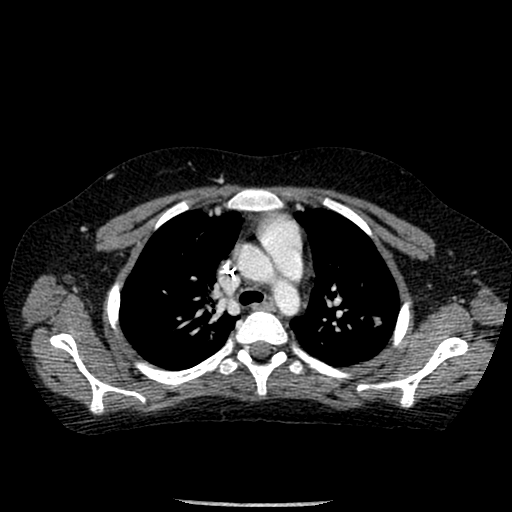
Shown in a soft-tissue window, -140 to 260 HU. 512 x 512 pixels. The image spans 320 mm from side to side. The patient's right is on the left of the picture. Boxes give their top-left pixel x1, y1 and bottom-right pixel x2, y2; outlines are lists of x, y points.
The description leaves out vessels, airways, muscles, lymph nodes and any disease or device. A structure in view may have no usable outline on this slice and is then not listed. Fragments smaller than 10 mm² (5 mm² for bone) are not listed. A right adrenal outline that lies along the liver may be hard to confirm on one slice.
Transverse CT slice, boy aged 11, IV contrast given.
Structures:
Right lung: outline [194, 210, 208, 218, 238, 214, 241, 224, 232, 246, 217, 262, 213, 280, 208, 273, 205, 290, 191, 298, 192, 302, 202, 300, 202, 305, 190, 317, 185, 318, 182, 313, 176, 315, 177, 324, 171, 331, 181, 330, 205, 317, 189, 329, 187, 335, 191, 339, 206, 329, 207, 343, 214, 340, 216, 333, 211, 326, 223, 316, 233, 318, 233, 326, 217, 349, 208, 352, 204, 347, 203, 354, 192, 365, 187, 367, 180, 363, 178, 368, 164, 367, 147, 359, 126, 336, 120, 322, 122, 291, 148, 241, 167, 222] with a hole [193, 273, 198, 277, 195, 284, 187, 280] with a hole [155, 283, 170, 294, 165, 296, 154, 285]; about 45.7 cm² on this slice. Spinal canal at x1=251 y1=342 x2=271 y2=358. Esophagus at x1=257 y1=301 x2=276 y2=312. The left lung is at outline [314, 210, 332, 212, 356, 226, 371, 241, 397, 291, 397, 314, 383, 346, 369, 358, 346, 365, 333, 365, 320, 353, 310, 352, 290, 324, 307, 313, 316, 284, 310, 238, 295, 215] with a hole [335, 280, 344, 298, 342, 305, 350, 309, 340, 319, 342, 331, 339, 334, 333, 331, 329, 322, 334, 310, 327, 309, 321, 297, 324, 293, 331, 294, 329, 286] with a hole [366, 309, 368, 315, 383, 318, 384, 323, 377, 330, 367, 318, 362, 322, 359, 320] with a hole [324, 316, 329, 319, 319, 335, 315, 330]; about 39.9 cm² on this slice. Skeleton at outline [62, 333, 68, 334, 72, 337, 75, 342, 79, 358, 87, 371, 92, 376, 102, 383, 113, 388, 130, 392, 136, 392, 141, 395, 144, 398, 144, 400, 142, 401, 133, 395, 108, 390, 105, 391, 101, 396, 103, 406, 102, 409, 93, 411, 91, 409, 93, 393, 92, 386, 89, 380, 79, 369, 73, 356, 69, 352, 62, 348, 52, 345, 50, 342, 50, 339, 53, 336]; x1=107 y1=285 x2=119 y2=326; outline [230, 340, 232, 343, 231, 350, 220, 360, 219, 363, 213, 369, 207, 370, 200, 375, 179, 384, 166, 384, 152, 379, 145, 374, 139, 367, 141, 364, 146, 364, 154, 370, 159, 370, 163, 372, 179, 372, 187, 370, 196, 366, 220, 351]; outline [182, 202, 186, 204, 186, 209, 173, 215, 157, 227, 156, 226, 158, 220, 168, 210]; x1=220 y1=359 x2=236 y2=374; x1=228 y1=190 x2=281 y2=210; x1=236 y1=312 x2=286 y2=343; outline [241, 350, 245, 350, 248, 353, 251, 359, 250, 362, 255, 366, 266, 366, 270, 364, 272, 357, 278, 352, 283, 352, 285, 354, 285, 360, 277, 365, 267, 376, 265, 381, 264, 393, 261, 394, 258, 392, 258, 386, 253, 374, 247, 365, 238, 358, 238, 353]; x1=290 y1=362 x2=301 y2=373; outline [295, 347, 307, 356, 341, 372, 344, 375, 342, 377, 335, 377, 320, 372, 304, 360, 294, 350]; outline [326, 199, 351, 210, 367, 224, 369, 232, 366, 232, 348, 217, 326, 205, 324, 203]; x1=358 y1=384 x2=369 y2=390; outline [452, 337, 463, 340, 467, 344, 467, 349, 462, 354, 446, 358, 429, 373, 422, 377, 414, 389, 413, 400, 409, 405, 404, 405, 402, 403, 404, 391, 400, 387, 395, 385, 375, 387, 380, 384, 402, 380, 417, 373, 429, 361, 438, 346, 444, 340]; outline [406, 304, 409, 313, 408, 325, 403, 337, 399, 343, 396, 344, 394, 337, 398, 315, 401, 309]. Outer skin contour at outline [181, 145, 206, 146, 249, 155, 271, 155, 321, 146, 371, 152, 400, 165, 443, 202, 510, 244, 510, 297, 495, 345, 474, 388, 448, 423, 439, 429, 412, 429, 270, 421, 191, 421, 85, 435, 62, 422, 37, 388, 22, 359, 4, 304, 3, 291, 16, 247, 34, 221, 74, 197, 113, 167, 146, 152].